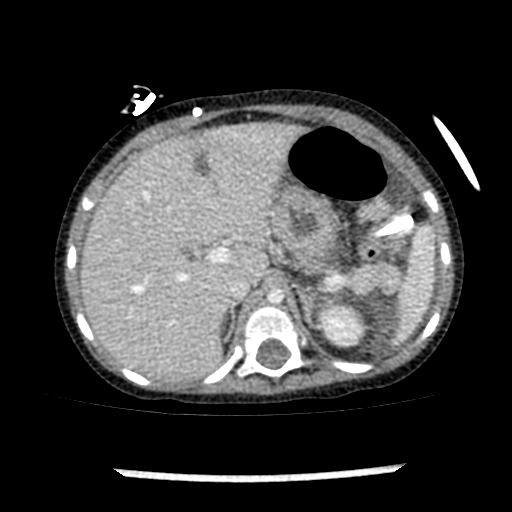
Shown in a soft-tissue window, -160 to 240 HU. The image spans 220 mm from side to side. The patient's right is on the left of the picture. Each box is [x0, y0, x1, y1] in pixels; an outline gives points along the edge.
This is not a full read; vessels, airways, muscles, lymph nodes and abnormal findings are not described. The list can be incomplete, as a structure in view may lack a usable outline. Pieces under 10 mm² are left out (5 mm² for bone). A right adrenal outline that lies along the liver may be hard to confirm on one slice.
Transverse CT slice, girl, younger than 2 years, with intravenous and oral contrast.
On this slice:
The liver is at outline 248,122 310,128 297,136 286,150 266,224 265,249 270,264 258,284 250,286 241,299 234,300 227,308 220,331 220,361 193,382 156,381 112,356 88,319 82,299 80,272 90,225 114,180 149,148 180,134 with a hole 184,245 193,251 193,261 181,252; about 70.7 cm² on this slice. Gallbladder: [181, 246, 194, 260]. The right adrenal gland is at [224, 303, 235, 343]. The spinal canal is at [257, 339, 289, 369]. Stomach at outline 289,184 300,186 318,195 335,212 340,224 341,240 337,250 331,256 325,259 311,258 291,250 274,239 270,225 272,208 279,193; about 7.4 cm² on this slice. Large intestine: outline 325,124 353,134 381,153 389,180 380,196 362,203 343,203 323,197 292,175 286,161 289,147 304,133; [356, 241, 380, 262]; about 11.7 cm² on this slice. Pancreas at [291, 254, 323, 275]; [347, 261, 401, 295]; about 3.5 cm² on this slice. The left adrenal gland is at [297, 290, 315, 325]. The left kidney is at [319, 303, 365, 346]; about 2.9 cm² on this slice. Small intestine: [355, 198, 415, 250]; about 3.8 cm² on this slice. The spleen is at outline 427,224 434,228 435,279 431,300 414,330 401,344 396,346 392,343 391,337 399,324 399,294 409,265 412,238 422,226; about 5.6 cm² on this slice. Skeleton at [68, 248, 74, 266]; [79, 316, 91, 335]; [82, 201, 91, 209]; [126, 371, 146, 383]; outline 236,346 239,346 242,351 240,357 233,363 230,369 223,377 217,381 206,383 205,380 216,370 219,369 234,354; outline 265,307 273,307 283,312 288,318 296,334 295,340 302,363 298,367 288,369 279,376 271,376 259,371 240,375 238,371 245,363 248,355 245,346 247,339 246,326 251,316 259,309 with a hole 271,338 277,339 284,344 290,353 284,364 276,370 264,366 256,357 260,344; [334, 362, 370, 373]; [424, 192, 437, 211]; [425, 316, 437, 335]; [442, 246, 448, 262]. Outer skin contour at outline 281,89 321,92 363,105 394,126 435,171 451,201 463,250 461,290 445,333 431,354 398,381 338,397 296,398 271,403 189,403 173,398 146,399 118,389 102,378 79,351 58,304 56,243 76,183 97,152 118,131 146,114 194,98 232,98.